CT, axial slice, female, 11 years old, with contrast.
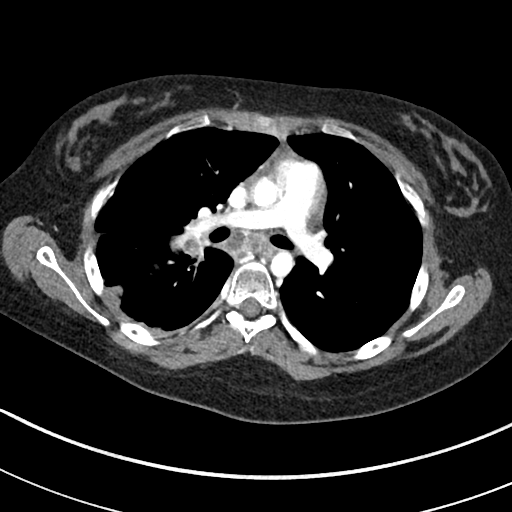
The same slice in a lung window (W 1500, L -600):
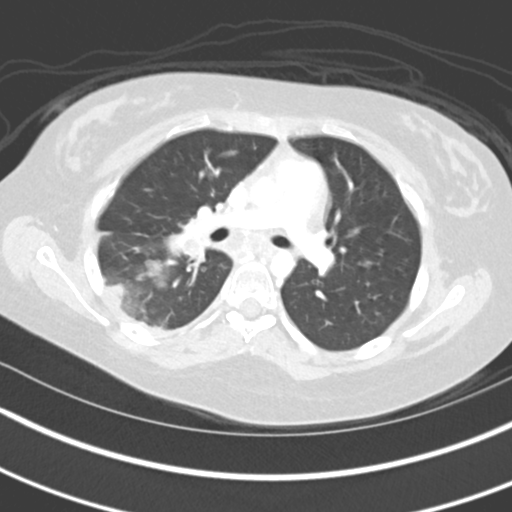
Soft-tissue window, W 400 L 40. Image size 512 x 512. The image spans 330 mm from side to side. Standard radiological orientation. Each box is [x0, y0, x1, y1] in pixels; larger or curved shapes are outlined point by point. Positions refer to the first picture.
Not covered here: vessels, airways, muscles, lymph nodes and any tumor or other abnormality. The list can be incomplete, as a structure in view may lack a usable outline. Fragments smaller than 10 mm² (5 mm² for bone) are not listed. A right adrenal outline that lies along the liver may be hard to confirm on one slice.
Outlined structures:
- Vertebral canal: [241, 299, 260, 317]
- Right lung: outline 200,128 264,134 273,137 277,144 237,183 223,202 217,203 213,209 201,206 181,226 179,233 173,233 167,239 167,247 174,256 184,254 193,261 185,269 189,272 193,268 194,277 205,259 207,248 225,253 232,265 219,292 199,315 185,325 165,329 129,315 123,301 126,289 120,283 106,283 98,264 98,244 106,232 96,228 96,221 122,177 133,166 161,143 with a hole 168,258 176,263 164,265 157,276 147,274 152,261 162,263; [210, 228, 228, 241]
- Left lung: outline 314,133 350,140 371,153 393,176 421,230 421,262 405,310 381,335 347,351 327,351 311,342 288,317 280,297 280,288 299,257 312,263 320,275 334,261 333,253 324,243 328,236 324,227 328,200 324,174 316,162 300,155 288,143 292,136
- Heart: outline 282,157 310,160 322,173 326,198 321,223 318,230 308,235 292,237 281,227 243,227 228,208 229,196 241,182 261,165
- Esophagus: [262, 248, 273, 260]
- Right breast: outline 169,76 207,78 219,84 223,93 208,106 166,117 141,128 108,151 76,183 58,183 47,176 42,165 44,146 53,127 67,113 112,88
- Left breast: outline 398,108 416,109 438,116 490,158 501,181 501,204 491,223 480,228 464,228 448,219 423,167 373,124 379,114
- Bone: outline 44,246 47,246 51,249 58,267 74,285 82,299 97,314 105,318 108,322 107,324 101,322 84,306 68,283 59,273 51,267 39,261 36,255 38,250; [84, 250, 102, 293]; outline 113,183 115,184 112,188 111,195 106,200 102,201 95,214 92,215 92,204 95,198 101,191 105,190 108,186; outline 126,323 133,323 141,326 149,333 156,343 151,345 145,345 135,342 121,330 122,324; outline 202,116 207,117 209,122 206,125 187,129 181,133 173,132 168,135 174,128 183,124 188,124; outline 216,313 214,318 208,323 203,326 197,327 199,324 209,319; outline 232,311 237,312 245,321 255,322 262,316 269,314 275,319 275,322 271,326 258,331 247,342 242,333 237,328 234,328 226,317 226,315; [227, 262, 276, 307]; outline 282,315 313,347 315,350 314,353 306,350 298,341 292,337 283,323; outline 331,124 348,131 353,137 351,138 342,135 327,133 322,130 324,126; outline 381,337 386,337 390,341 385,348 368,358 356,357 359,350 365,344; outline 398,180 406,183 417,194 417,197 420,200 423,207 424,216 422,219 424,222 420,220 420,215 418,211 403,193; outline 457,285 463,287 464,293 461,299 455,305 443,309 437,313 411,335 404,335 406,331 414,328 429,317 443,303 450,291; outline 422,268 427,274 427,287 420,302 413,309 411,307 413,289 416,279
- Body surface (skin): outline 164,74 214,74 385,94 443,116 483,145 510,179 511,186 510,344 457,383 408,405 354,419 273,425 233,419 144,391 1,315 1,180 20,165 47,128 79,101 117,84